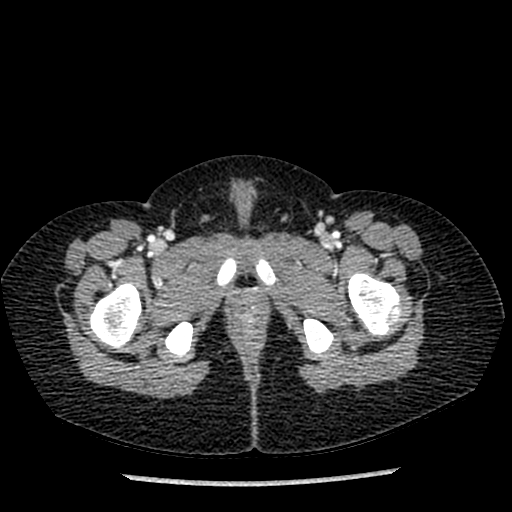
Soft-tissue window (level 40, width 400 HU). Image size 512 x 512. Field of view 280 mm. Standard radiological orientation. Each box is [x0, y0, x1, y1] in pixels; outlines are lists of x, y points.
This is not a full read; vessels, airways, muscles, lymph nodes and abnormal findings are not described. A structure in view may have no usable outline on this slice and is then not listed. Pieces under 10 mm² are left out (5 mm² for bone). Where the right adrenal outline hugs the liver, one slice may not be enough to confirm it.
Axial CT, male, 5 years old, IV and oral contrast given.
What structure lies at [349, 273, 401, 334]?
Left proximal femur.
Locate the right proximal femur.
At [91, 284, 140, 345]; 6.5 cm².
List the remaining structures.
Rectum: [236, 300, 254, 331]; 1.4 cm²
Prostate: [238, 287, 254, 298]
Other bones: [165, 321, 193, 357]; [217, 259, 235, 285]; [258, 262, 276, 284]; [303, 319, 333, 353]
Skin surface: outline 242,154 268,156 295,164 339,190 375,190 412,198 438,211 466,236 489,270 502,305 495,344 470,391 442,408 370,441 324,453 290,457 252,452 218,456 157,453 89,431 54,412 34,383 16,344 1,298 3,269 30,236 69,210 97,202 139,200 186,168 206,160